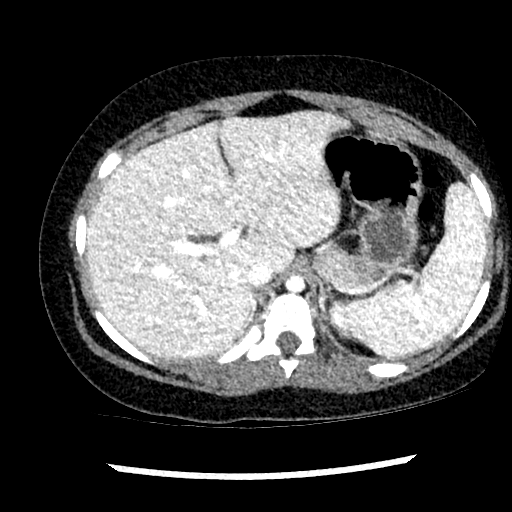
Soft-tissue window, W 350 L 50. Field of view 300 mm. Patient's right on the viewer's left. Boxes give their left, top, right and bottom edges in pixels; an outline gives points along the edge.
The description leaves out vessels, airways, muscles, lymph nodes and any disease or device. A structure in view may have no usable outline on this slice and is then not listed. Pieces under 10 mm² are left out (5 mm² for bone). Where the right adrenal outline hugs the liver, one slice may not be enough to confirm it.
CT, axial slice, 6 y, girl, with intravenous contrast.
Anatomy:
- Liver: outline (304, 110) (328, 112) (352, 123) (328, 137) (320, 151) (321, 164) (340, 201) (334, 229) (319, 242) (296, 248) (286, 268) (249, 295) (248, 314) (236, 335) (225, 344) (185, 357) (160, 356) (139, 348) (102, 310) (88, 264) (89, 221) (115, 172) (136, 152) (199, 124) (222, 118) (263, 118); 151.6 cm²
- Right adrenal gland: outline (252, 295) (253, 298) (256, 300) (256, 308) (252, 320) (244, 329) (243, 327) (252, 310) (250, 301)
- Spinal canal: outline (283, 331) (294, 332) (301, 339) (300, 344) (291, 353) (285, 353) (275, 342) (277, 335)
- Pancreas: outline (329, 241) (336, 242) (345, 251) (361, 259) (368, 279) (366, 285) (355, 288) (342, 288) (329, 283) (317, 275) (311, 264) (312, 253) (316, 248); 6.5 cm²
- Left adrenal gland: left=318, top=284, right=333, bottom=313
- Stomach: outline (338, 133) (362, 134) (395, 142) (411, 152) (419, 162) (421, 197) (414, 213) (419, 225) (415, 255) (406, 269) (380, 284) (369, 278) (364, 264) (359, 221) (366, 210) (345, 189) (333, 183) (322, 161) (324, 145); 33.2 cm²
- Left kidney: outline (335, 300) (338, 300) (341, 303) (345, 312) (350, 329) (350, 336) (348, 338) (344, 337) (336, 329) (330, 320) (329, 309); 1.8 cm²
- Spleen: outline (455, 181) (465, 183) (473, 191) (486, 221) (486, 257) (475, 297) (458, 325) (432, 347) (405, 357) (378, 355) (352, 337) (344, 302) (367, 298) (390, 284) (413, 283) (419, 278) (444, 234) (446, 193); 40.9 cm²
- Large intestine: outline (426, 196) (432, 197) (437, 204) (437, 213) (434, 219) (430, 222) (420, 221) (416, 216) (418, 207) (421, 201); outline (427, 167) (437, 168) (442, 172) (444, 176) (444, 181) (438, 189) (431, 189) (424, 185) (422, 179) (422, 171); 3.0 cm²
- Bones: outline (80, 216) (83, 216) (86, 223) (86, 243) (81, 254) (78, 251) (75, 241) (76, 224); outline (97, 312) (99, 312) (121, 335) (138, 351) (141, 352) (149, 361) (139, 359) (118, 345) (100, 325) (96, 317); outline (111, 153) (115, 153) (121, 160) (115, 168) (107, 175) (104, 177) (100, 177) (100, 167) (105, 159); outline (292, 293) (304, 299) (310, 310) (311, 325) (314, 332) (312, 338) (314, 349) (312, 352) (297, 354) (295, 351) (302, 341) (295, 332) (284, 330) (275, 339) (275, 344) (280, 350) (278, 355) (268, 354) (259, 359) (251, 360) (246, 351) (229, 362) (218, 360) (256, 326) (261, 333) (256, 342) (258, 344) (264, 338) (265, 316) (270, 311) (270, 305) (276, 298); left=279, top=359, right=298, bottom=377; outline (379, 363) (400, 364) (405, 366) (405, 369) (394, 376) (377, 376) (372, 373) (369, 370) (369, 368) (370, 366); outline (485, 282) (489, 284) (489, 287) (487, 296) (481, 309) (470, 325) (462, 333) (456, 336) (481, 286); outline (472, 174) (474, 174) (483, 184) (488, 193) (491, 203) (491, 214) (489, 216) (487, 216) (484, 213) (482, 206) (471, 185) (470, 176)
- Skin surface: outline (275, 54) (346, 55) (400, 68) (446, 94) (477, 129) (510, 213) (510, 298) (484, 368) (474, 380) (454, 394) (407, 409) (340, 421) (196, 423) (140, 413) (116, 402) (77, 369) (60, 344) (42, 297) (38, 247) (52, 186) (81, 134) (117, 95) (156, 72) (214, 57)